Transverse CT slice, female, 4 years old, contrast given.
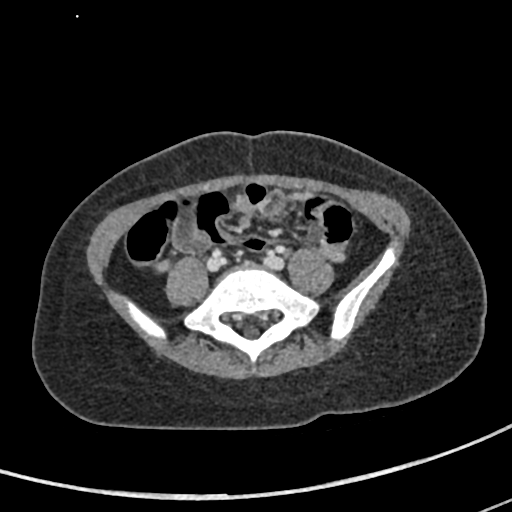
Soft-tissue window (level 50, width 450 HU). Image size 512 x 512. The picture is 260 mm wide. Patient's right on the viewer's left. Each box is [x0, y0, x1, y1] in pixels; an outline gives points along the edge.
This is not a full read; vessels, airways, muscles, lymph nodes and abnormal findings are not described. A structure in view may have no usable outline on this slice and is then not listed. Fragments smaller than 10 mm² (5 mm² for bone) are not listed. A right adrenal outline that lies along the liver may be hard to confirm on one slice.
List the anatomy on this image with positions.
Small bowel: outline 183,196 193,196 196,199 194,228 198,232 203,232 207,235 211,244 207,251 186,254 179,251 172,243 171,224 179,215 179,200; outline 250,182 277,186 284,194 312,191 343,203 351,212 354,221 352,236 344,249 347,258 341,262 331,262 308,240 309,227 303,213 303,205 298,200 287,200 284,209 276,216 271,217 254,209 250,214 249,226 241,227 239,219 244,212 241,210 232,212 231,204 234,197 242,194 244,187. Large bowel at outline 169,199 175,199 177,201 178,213 169,225 170,240 163,249 161,257 148,266 139,266 133,263 128,257 125,247 126,235 129,229 144,213; outline 211,190 221,191 229,201 229,214 221,216 218,220 218,225 227,233 232,235 258,234 265,239 296,239 298,242 296,244 272,243 262,251 250,250 238,245 213,243 206,232 196,228 198,195. Bone at outline 128,302 131,303 158,326 163,331 164,336 162,337 150,334 142,328 130,313; outline 248,270 263,270 273,275 317,305 317,310 304,325 295,327 284,338 270,344 253,361 245,351 232,343 193,329 185,323 187,316 229,275 with a hole 272,308 279,309 284,317 256,340 242,337 218,319 224,311 252,312; outline 390,248 393,251 394,261 368,289 359,304 350,330 339,339 332,337 332,326 338,305 347,294 360,284 376,268 386,251. Body surface (skin) at outline 279,130 316,134 351,146 410,177 446,209 471,246 485,282 485,329 481,346 472,362 452,382 414,401 363,413 332,415 286,429 127,429 96,425 73,415 49,393 32,356 42,268 50,245 66,218 85,197 114,174 178,142 209,132 252,134.